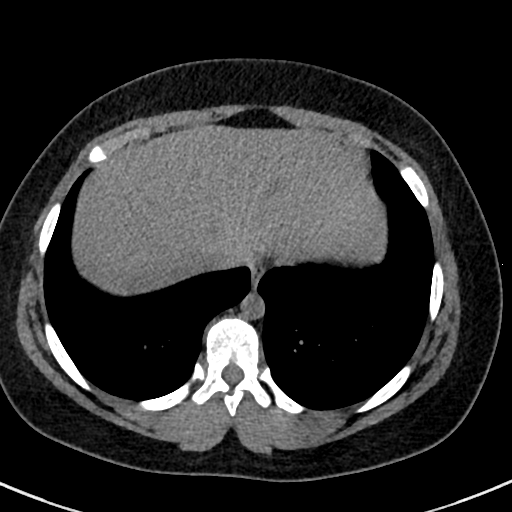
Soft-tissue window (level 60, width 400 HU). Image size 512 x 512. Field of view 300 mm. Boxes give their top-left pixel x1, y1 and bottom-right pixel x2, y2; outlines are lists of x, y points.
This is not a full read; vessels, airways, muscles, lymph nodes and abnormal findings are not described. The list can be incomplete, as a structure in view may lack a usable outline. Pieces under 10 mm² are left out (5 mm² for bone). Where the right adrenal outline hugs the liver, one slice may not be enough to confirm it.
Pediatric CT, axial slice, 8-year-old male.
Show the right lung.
Outline [81, 178, 71, 214, 69, 259, 77, 277, 98, 292, 112, 298, 135, 298, 165, 290, 202, 274, 235, 268, 249, 271, 249, 290, 240, 301, 222, 309, 205, 324, 189, 376, 164, 395, 131, 399, 99, 387, 76, 366, 50, 320, 44, 296, 46, 253, 62, 205, 70, 189]; area 61.3 cm².
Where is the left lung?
Outline [374, 152, 395, 167, 427, 217, 433, 247, 427, 314, 413, 352, 386, 383, 360, 401, 332, 409, 313, 409, 287, 395, 272, 376, 262, 336, 266, 302, 258, 285, 273, 268, 314, 264, 353, 274, 384, 263, 390, 249, 390, 216, 388, 202, 374, 182]; area 81.3 cm².
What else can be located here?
Liver: outline [201, 125, 317, 130, 336, 134, 356, 145, 365, 156, 365, 170, 380, 218, 379, 232, 372, 246, 354, 258, 261, 259, 233, 267, 203, 270, 137, 293, 115, 293, 85, 277, 74, 261, 71, 238, 77, 201, 88, 178, 104, 162, 127, 148]; area 136.0 cm²
Vertebral canal: x1=222 y1=364 x2=243 y2=384
Esophagus: x1=252 y1=263 x2=264 y2=278
Bone: outline [57, 204, 59, 206, 57, 219, 49, 241, 44, 251, 42, 252, 39, 246, 39, 239, 42, 227, 47, 215, 51, 209]; outline [47, 325, 50, 326, 54, 331, 65, 352, 86, 383, 88, 388, 83, 387, 77, 383, 65, 371, 56, 359, 48, 344, 46, 337]; x1=90 y1=146 x2=105 y2=161; outline [185, 385, 187, 385, 187, 393, 185, 396, 179, 402, 168, 408, 160, 410, 151, 410, 146, 409, 141, 404, 146, 400, 151, 400, 165, 396]; outline [235, 318, 249, 325, 257, 336, 256, 367, 258, 372, 256, 379, 267, 395, 269, 403, 265, 407, 261, 405, 249, 390, 243, 389, 235, 413, 232, 415, 224, 398, 227, 395, 233, 395, 236, 386, 244, 378, 244, 371, 236, 363, 234, 352, 220, 374, 228, 389, 224, 392, 220, 390, 214, 392, 199, 404, 192, 397, 203, 385, 208, 375, 208, 332, 222, 320]; x1=193 y1=364 x2=203 y2=379; outline [266, 368, 268, 368, 269, 375, 277, 387, 302, 408, 300, 411, 292, 413, 277, 405, 276, 397, 272, 388, 266, 381, 260, 378, 260, 376]; outline [406, 367, 409, 369, 409, 373, 398, 390, 381, 403, 369, 409, 359, 411, 359, 409, 380, 389]; outline [408, 167, 413, 170, 422, 182, 426, 190, 428, 201, 425, 206, 419, 201, 408, 183, 402, 176, 401, 171]; x1=430 y1=264 x2=443 y2=318
Body surface (skin): outline [213, 58, 275, 58, 305, 62, 379, 86, 424, 116, 461, 167, 495, 247, 502, 284, 501, 324, 493, 359, 475, 402, 462, 422, 430, 449, 384, 467, 312, 481, 278, 482, 152, 473, 114, 465, 49, 439, 32, 428, 1, 393, 1, 212, 49, 142, 92, 101, 155, 70]